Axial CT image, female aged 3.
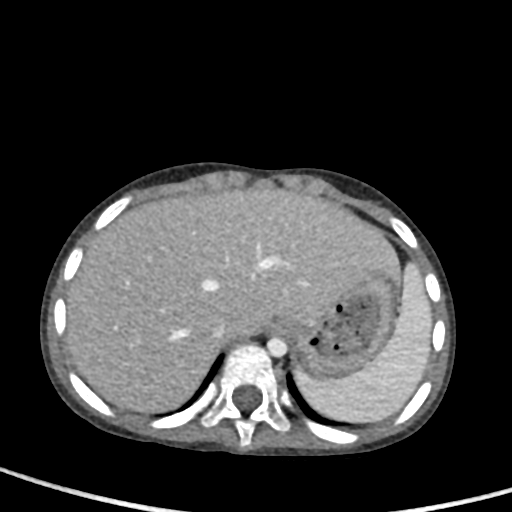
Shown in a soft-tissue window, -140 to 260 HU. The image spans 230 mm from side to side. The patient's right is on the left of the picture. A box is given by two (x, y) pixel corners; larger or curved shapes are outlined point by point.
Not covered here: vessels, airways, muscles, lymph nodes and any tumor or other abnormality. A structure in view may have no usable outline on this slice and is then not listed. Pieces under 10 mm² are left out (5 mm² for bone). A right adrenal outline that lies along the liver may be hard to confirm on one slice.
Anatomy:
The spinal canal is at (233, 385)-(261, 410). The left lung is at outline (290, 381) (298, 396) (314, 414) (314, 416) (308, 414) (300, 404) (289, 386). Esophagus at (265, 317)-(294, 337). The liver is at outline (236, 188) (296, 190) (343, 208) (388, 240) (399, 262) (401, 284) (396, 287) (386, 275) (370, 274) (348, 289) (308, 326) (281, 314) (267, 317) (256, 332) (226, 341) (216, 352) (194, 392) (174, 409) (139, 412) (110, 403) (81, 375) (67, 341) (70, 288) (90, 246) (112, 222) (145, 202). The spleen is at outline (409, 260) (423, 282) (432, 319) (429, 354) (416, 388) (395, 413) (379, 421) (352, 423) (322, 416) (301, 394) (293, 369) (297, 367) (315, 379) (333, 380) (349, 376) (370, 363) (384, 349) (396, 328) (405, 263). The stomach is at outline (375, 276) (387, 279) (394, 291) (393, 325) (385, 343) (370, 360) (348, 374) (322, 378) (308, 373) (301, 366) (290, 341) (296, 327) (313, 327) (352, 289). Skeleton at (54, 301)-(65, 331); (64, 250)-(81, 278); outline (72, 376) (77, 377) (93, 392) (103, 402) (109, 412) (103, 413) (90, 405) (75, 389) (71, 381); (97, 199)-(127, 227); outline (210, 386) (213, 386) (215, 388) (215, 392) (212, 398) (187, 421) (173, 427) (155, 426) (154, 424) (156, 421) (189, 408) (202, 397); outline (246, 347) (261, 350) (269, 361) (275, 382) (276, 401) (288, 423) (286, 429) (277, 429) (264, 420) (255, 421) (252, 419) (252, 413) (262, 403) (263, 395) (257, 385) (249, 382) (240, 383) (233, 389) (231, 400) (239, 414) (236, 418) (222, 417) (210, 425) (204, 423) (204, 418) (213, 409) (221, 393) (222, 380) (230, 356) (235, 351); (237, 421)-(252, 443); (281, 394)-(287, 402); outline (311, 423) (346, 432) (354, 436) (354, 439) (346, 443) (337, 443) (330, 441) (315, 434) (310, 428); (393, 220)-(415, 245); (399, 384)-(429, 421); (426, 275)-(439, 300); (433, 322)-(443, 348). The outer skin contour is at outline (198, 162) (258, 168) (316, 168) (344, 174) (385, 195) (418, 227) (434, 250) (449, 285) (455, 315) (455, 353) (445, 392) (433, 413) (417, 430) (395, 443) (353, 457) (327, 460) (245, 459) (223, 453) (180, 451) (117, 437) (92, 425) (65, 403) (48, 375) (40, 344) (44, 290) (62, 246) (78, 223) (121, 187) (164, 168).